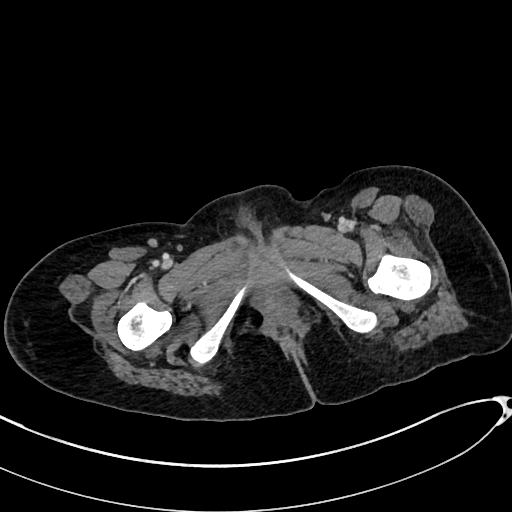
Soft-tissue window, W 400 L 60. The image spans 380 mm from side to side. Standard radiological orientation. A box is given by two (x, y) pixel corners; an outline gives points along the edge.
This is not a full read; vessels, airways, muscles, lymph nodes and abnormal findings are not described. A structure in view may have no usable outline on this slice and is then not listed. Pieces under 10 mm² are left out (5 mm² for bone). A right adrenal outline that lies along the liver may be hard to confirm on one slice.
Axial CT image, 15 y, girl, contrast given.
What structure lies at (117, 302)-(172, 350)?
Right proximal femur.
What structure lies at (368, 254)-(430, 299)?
Left proximal femur.
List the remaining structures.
- Other bones: outline (242, 289) (243, 293) (241, 299) (219, 340) (215, 353) (204, 362) (201, 363) (197, 361) (192, 357) (190, 350) (218, 322) (236, 295); outline (291, 273) (340, 302) (373, 313) (376, 317) (376, 322) (374, 326) (370, 330) (363, 332) (352, 329) (332, 309) (302, 288) (290, 276)
- Outer skin contour: outline (377, 166) (410, 166) (425, 170) (449, 184) (467, 202) (510, 271) (510, 343) (491, 353) (447, 363) (420, 377) (348, 403) (316, 405) (292, 415) (249, 421) (184, 421) (85, 401) (41, 383) (12, 357) (2, 334) (2, 321) (10, 298) (24, 275) (62, 244) (130, 224) (183, 222) (209, 202) (255, 186) (279, 186) (297, 198) (306, 199) (336, 185) (354, 172)